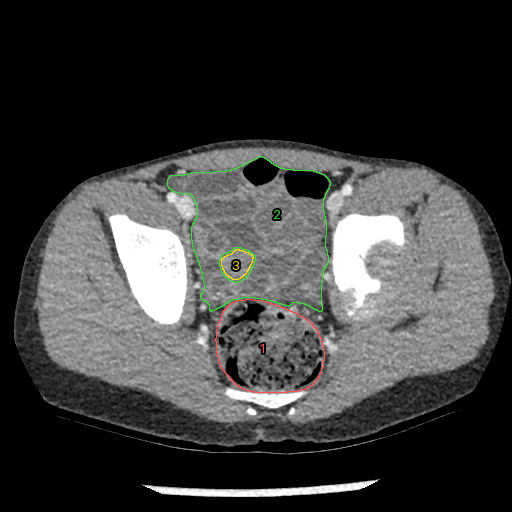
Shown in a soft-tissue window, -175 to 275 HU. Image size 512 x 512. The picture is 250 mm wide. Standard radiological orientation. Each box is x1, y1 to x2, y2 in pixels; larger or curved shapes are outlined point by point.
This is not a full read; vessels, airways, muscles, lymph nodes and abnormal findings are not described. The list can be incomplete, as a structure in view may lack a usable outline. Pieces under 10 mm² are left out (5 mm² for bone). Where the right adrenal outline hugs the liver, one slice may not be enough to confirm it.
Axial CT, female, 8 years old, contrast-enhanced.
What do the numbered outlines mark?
1: rectum
2: small intestine
3: uterus and cervix
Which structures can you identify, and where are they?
- Small intestine: outline [259, 156, 281, 168, 319, 172, 330, 181, 323, 199, 328, 262, 322, 274, 321, 311, 303, 303, 292, 302, 288, 306, 254, 297, 233, 299, 210, 311, 209, 305, 200, 297, 204, 283, 191, 240, 191, 226, 197, 207, 189, 193, 169, 189, 167, 179, 170, 175, 230, 170] with a hole [235, 247, 245, 249, 255, 257, 248, 274, 237, 282, 227, 278, 219, 265, 220, 257]
- Rectum: outline [245, 299, 262, 300, 288, 309, 316, 328, 323, 344, 324, 360, 312, 385, 297, 391, 254, 392, 236, 385, 223, 371, 216, 352, 218, 322, 230, 303]
- Uterus and cervix: outline [236, 249, 248, 252, 252, 255, 253, 258, 246, 273, 238, 279, 232, 279, 224, 272, 221, 265, 221, 259]
- Left femoral head: x1=376 y1=256 x2=394 y2=268
- Other bones: outline [117, 214, 123, 214, 144, 226, 168, 230, 179, 239, 185, 258, 186, 292, 181, 314, 173, 323, 155, 320, 145, 312, 134, 296, 110, 224, 110, 218]; outline [229, 389, 256, 394, 300, 394, 292, 401, 276, 407, 269, 407, 254, 401, 233, 398, 229, 396, 227, 393]; outline [351, 214, 395, 216, 403, 227, 401, 244, 383, 240, 372, 245, 367, 251, 363, 261, 365, 269, 368, 275, 380, 284, 379, 288, 368, 293, 363, 304, 356, 308, 352, 293, 348, 290, 342, 291, 337, 286, 332, 264, 336, 227, 341, 220]
- Skin surface: outline [241, 139, 294, 141, 358, 155, 414, 162, 456, 182, 481, 204, 510, 259, 510, 301, 489, 358, 467, 393, 436, 411, 357, 439, 334, 443, 282, 442, 233, 447, 187, 443, 131, 431, 70, 413, 46, 399, 18, 348, 14, 315, 26, 255, 48, 215, 75, 187, 96, 175, 204, 144]